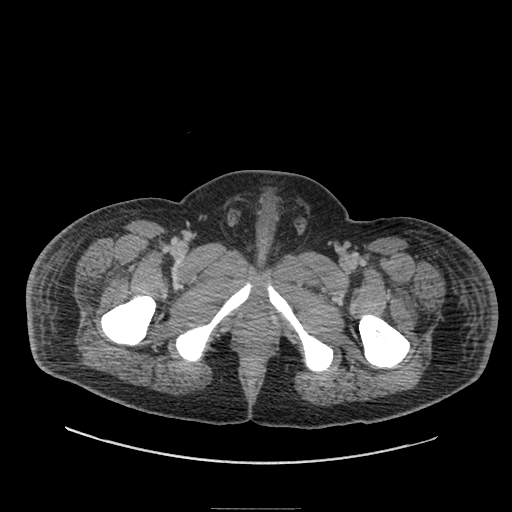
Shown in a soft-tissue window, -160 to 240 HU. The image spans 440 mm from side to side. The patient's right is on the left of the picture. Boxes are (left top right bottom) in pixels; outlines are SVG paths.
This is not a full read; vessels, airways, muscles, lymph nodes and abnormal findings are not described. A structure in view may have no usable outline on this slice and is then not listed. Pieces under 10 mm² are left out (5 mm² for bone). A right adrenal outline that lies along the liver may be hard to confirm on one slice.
Transverse CT slice, 15 y, male, with intravenous and oral contrast.
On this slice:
The rectum is at (241 338 265 373). The prostate is at (243 310 271 337). The right proximal femur is at (101 296 155 343). Left proximal femur: (359 315 409 366). The other bones are at outline M248 284L250 288L247 297L238 306L226 314L213 327L201 352V355L193 361L187 360L180 355L176 347V340L187 331L207 325L224 304L236 292Z; outline M270 286L284 299L303 329L310 336L331 349L332 359L330 364L324 370L315 371L307 365L303 344L298 333L286 317L270 301L268 290V287Z. The skin surface is at outline M240 170L300 174L325 187L357 220L396 216L416 218L443 228L467 245L491 279L498 312L491 351L478 378L441 401L400 417L375 423L300 429L271 427L249 421L216 425L146 413L57 379L38 366L28 339L26 284L37 257L60 231L104 206L136 198L178 200L218 176Z.